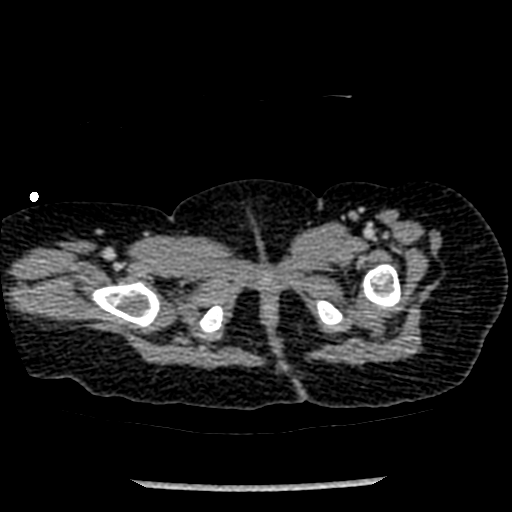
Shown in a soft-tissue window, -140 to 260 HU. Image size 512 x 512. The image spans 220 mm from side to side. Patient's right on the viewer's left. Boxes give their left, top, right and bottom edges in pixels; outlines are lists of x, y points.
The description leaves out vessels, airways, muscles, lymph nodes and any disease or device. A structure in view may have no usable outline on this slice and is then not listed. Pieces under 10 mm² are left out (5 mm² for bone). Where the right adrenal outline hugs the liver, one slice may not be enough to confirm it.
Pediatric CT, axial slice, girl, younger than 2 years, IV and oral contrast given.
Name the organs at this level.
Right proximal femur and left proximal femur.
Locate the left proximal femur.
At left=363, top=264, right=400, bottom=306.
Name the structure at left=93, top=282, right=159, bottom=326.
Right proximal femur.
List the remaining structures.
- Other bones: left=200, top=306, right=222, bottom=332; left=317, top=301, right=341, bottom=324
- Skin surface: outline (243, 179) (278, 180) (311, 189) (352, 181) (377, 184) (429, 181) (447, 186) (466, 198) (485, 219) (510, 263) (511, 291) (464, 379) (434, 397) (390, 407) (339, 409) (282, 404) (230, 410) (148, 404) (102, 396) (69, 381) (39, 376) (27, 366) (1, 304) (0, 240) (3, 219) (34, 202) (85, 200) (167, 208) (208, 188)